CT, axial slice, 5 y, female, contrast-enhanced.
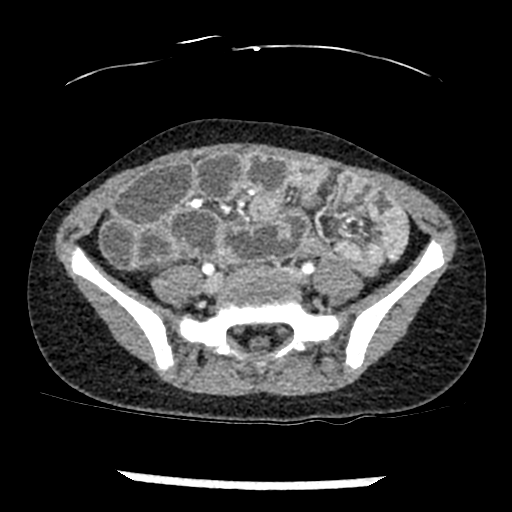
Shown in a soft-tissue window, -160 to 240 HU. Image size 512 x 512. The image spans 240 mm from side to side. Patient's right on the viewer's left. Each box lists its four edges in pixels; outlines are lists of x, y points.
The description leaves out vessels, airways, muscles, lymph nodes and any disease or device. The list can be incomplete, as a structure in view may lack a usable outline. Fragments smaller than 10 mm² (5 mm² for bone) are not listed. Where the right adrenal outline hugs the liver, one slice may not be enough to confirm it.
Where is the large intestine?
Outline (310, 234) (315, 235) (335, 255) (351, 261) (372, 264) (378, 268) (378, 272) (372, 276) (367, 276) (339, 261) (320, 255) (300, 258) (299, 254) (301, 247) (305, 239).
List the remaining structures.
Small intestine: outline (222, 152) (261, 152) (324, 164) (329, 168) (329, 174) (316, 188) (323, 201) (315, 207) (303, 209) (310, 226) (293, 254) (228, 267) (211, 259) (192, 258) (156, 268) (131, 270) (113, 265) (104, 256) (98, 241) (99, 229) (108, 217) (111, 201) (123, 186) (152, 167) (194, 161); outline (344, 170) (357, 173) (379, 185) (405, 212) (409, 224) (407, 243) (395, 261) (375, 264) (349, 259) (334, 251) (333, 246) (338, 240) (347, 240) (364, 246) (370, 243) (378, 231) (367, 213) (345, 218) (337, 218) (332, 214) (331, 207) (338, 177)
Bones: outline (77, 248) (113, 286) (150, 309) (161, 320) (165, 328) (166, 341) (170, 347) (173, 360) (173, 363) (166, 369) (161, 369) (157, 364) (153, 348) (133, 316) (106, 291) (73, 271) (71, 259) (73, 252); outline (289, 302) (298, 304) (307, 314) (313, 316) (335, 317) (338, 327) (327, 339) (304, 341) (303, 349) (293, 347) (277, 357) (276, 354) (287, 346) (294, 336) (293, 328) (286, 322) (262, 321) (229, 326) (226, 330) (226, 344) (234, 353) (231, 351) (226, 354) (219, 353) (216, 346) (208, 346) (200, 341) (190, 341) (180, 331) (180, 323) (185, 318) (199, 323) (206, 322) (214, 318) (221, 309) (231, 305) (238, 308) (248, 306) (259, 308) (264, 305) (277, 303) (281, 305); outline (432, 241) (440, 246) (444, 262) (416, 282) (391, 305) (368, 342) (361, 364) (353, 368) (346, 363) (346, 348) (350, 332) (357, 317) (364, 310) (391, 293) (407, 278) (419, 263)
Skin surface: outline (210, 118) (276, 122) (333, 134) (437, 187) (457, 203) (471, 223) (481, 247) (485, 266) (486, 315) (472, 359) (445, 392) (418, 407) (381, 416) (284, 425) (220, 423) (122, 411) (78, 392) (56, 374) (37, 344) (27, 303) (30, 261) (46, 219) (72, 192) (143, 142) (174, 126)